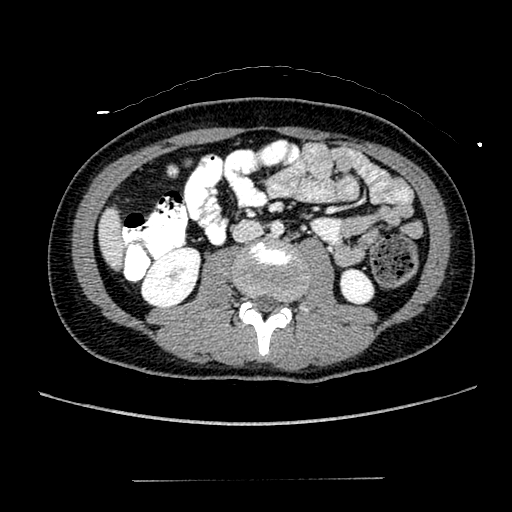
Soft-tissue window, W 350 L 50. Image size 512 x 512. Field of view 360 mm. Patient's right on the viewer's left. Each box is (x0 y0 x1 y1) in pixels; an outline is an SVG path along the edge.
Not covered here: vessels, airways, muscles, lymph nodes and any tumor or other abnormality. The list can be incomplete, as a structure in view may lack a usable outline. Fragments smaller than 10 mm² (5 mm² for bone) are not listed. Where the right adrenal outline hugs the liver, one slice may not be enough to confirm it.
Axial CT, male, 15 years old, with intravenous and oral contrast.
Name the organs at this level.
Liver, large intestine, right kidney, small intestine and left kidney.
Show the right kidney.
Outline M187 247L196 249L200 254L199 272L192 289L182 300L173 305L157 307L149 304L142 294V284L148 270L163 255Z; 12.8 cm².
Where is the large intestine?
Outline M171 187L182 193L187 210L185 245L170 249L154 259L141 279H128L124 275L126 258L124 216L134 209L145 208L162 191Z; outline M186 159H190L191 163L189 165L182 167L177 176L173 177L168 174L166 171V167L169 164L181 162Z; (369 230 420 288); 32.0 cm².
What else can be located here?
- Liver: (98 207 123 272); 6.1 cm²
- Small intestine: outline M279 138L300 147L307 142L349 146L403 179L415 195L411 219L422 224L421 235L415 238L396 227L373 240L359 263L341 267L334 259V249L311 229L309 222L317 216L377 215L378 209L370 202L368 190L361 179H357L360 195L355 200L318 203L279 197L262 207L249 209L239 207L238 198L223 179L215 187V198L226 217L227 230L222 245L211 244L190 216L183 191L185 182L200 159L208 153L222 158L233 150H250Z; 77.6 cm²
- Left kidney: (340 269 374 303); 4.6 cm²
- Bones: outline M246 302H248L251 305V307L260 315L264 321L271 316L279 313L285 308L288 309L291 314V317L285 326L278 327L272 332L268 350L264 354L260 353L258 350V337L254 327L251 324L245 323L240 316V308Z; outline M259 243L263 244L267 249L278 250L283 252L287 256V260L281 263L261 261L256 255V253L252 250Z
- Skin surface: outline M258 96L312 100L372 113L401 128L436 159L461 196L473 237V281L458 320L438 343L414 357L372 371L318 383L160 377L119 367L92 356L63 325L54 306L48 280L50 231L70 181L103 145L147 118L196 102Z